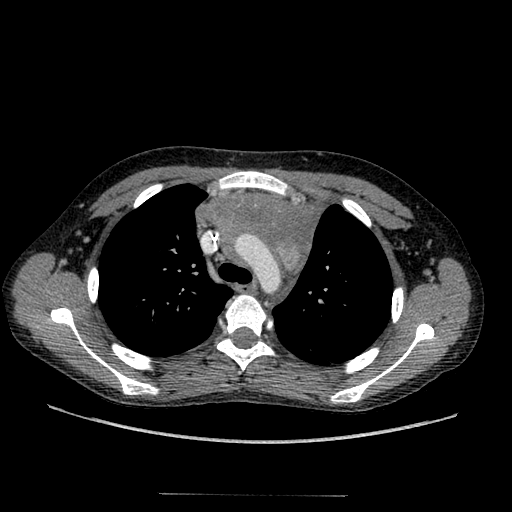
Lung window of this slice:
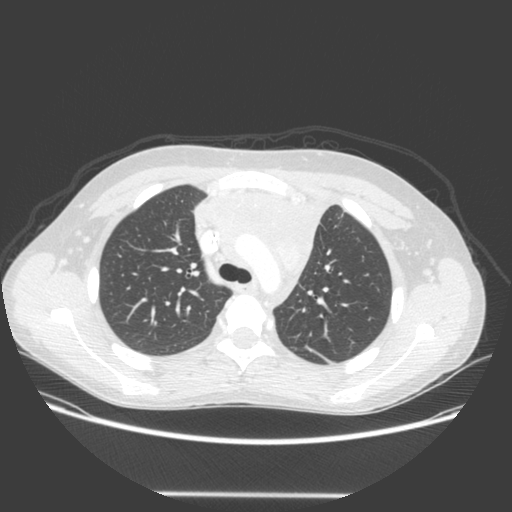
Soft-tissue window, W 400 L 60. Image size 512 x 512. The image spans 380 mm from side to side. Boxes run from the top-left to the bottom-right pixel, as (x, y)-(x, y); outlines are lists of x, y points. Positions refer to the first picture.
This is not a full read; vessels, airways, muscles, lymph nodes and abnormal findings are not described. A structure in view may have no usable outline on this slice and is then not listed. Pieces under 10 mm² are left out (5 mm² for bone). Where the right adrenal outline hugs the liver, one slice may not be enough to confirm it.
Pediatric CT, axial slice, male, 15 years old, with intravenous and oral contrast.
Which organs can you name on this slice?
Right lung, spinal canal, esophagus and left lung.
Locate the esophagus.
Outline (254, 280) (258, 289) (256, 294) (240, 293) (236, 290) (235, 286) (247, 285).
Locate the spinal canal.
Outline (243, 326) (247, 326) (251, 329) (254, 338) (247, 347) (242, 348) (237, 345) (233, 339) (233, 336) (235, 330).
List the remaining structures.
- Right lung: outline (183, 184) (190, 184) (205, 193) (193, 209) (195, 238) (207, 277) (214, 284) (227, 287) (231, 294) (215, 317) (210, 333) (202, 341) (178, 353) (149, 355) (129, 347) (108, 324) (98, 296) (100, 257) (112, 231) (125, 216) (153, 196) with a hole (170, 247) (174, 247) (177, 253) (168, 252)
- Left lung: outline (334, 205) (375, 237) (391, 275) (391, 302) (384, 327) (363, 350) (339, 362) (325, 357) (326, 363) (321, 364) (299, 357) (280, 340) (273, 310) (297, 284) (310, 257) (320, 219) with a hole (319, 297) (324, 300) (324, 306) (317, 302)
- Bones: outline (63, 307) (67, 308) (70, 311) (73, 323) (79, 337) (92, 352) (111, 368) (122, 375) (136, 381) (149, 384) (157, 391) (155, 393) (148, 392) (144, 395) (132, 395) (129, 393) (125, 393) (117, 376) (86, 350) (80, 343) (78, 337) (71, 327) (67, 324) (55, 322) (51, 318) (50, 314) (53, 309); outline (94, 268) (97, 271) (98, 285) (96, 298) (94, 301) (92, 301) (88, 294) (87, 281) (90, 271); outline (114, 344) (148, 358) (149, 367) (144, 369) (138, 369) (128, 365) (115, 354) (112, 348); outline (157, 184) (161, 185) (161, 188) (135, 207) (134, 202) (137, 197) (150, 186); outline (225, 339) (229, 339) (237, 348) (240, 349) (249, 349) (260, 341) (268, 346) (273, 353) (262, 354) (255, 357) (247, 364) (244, 369) (242, 369) (233, 358) (217, 348) (217, 345); outline (247, 171) (259, 172) (272, 176) (285, 184) (286, 187) (284, 189) (284, 192) (282, 194) (261, 187) (234, 187) (227, 192) (220, 189) (220, 180) (222, 178) (232, 173); outline (243, 295) (252, 297) (259, 304) (265, 315) (265, 318) (261, 323) (261, 330) (259, 335) (257, 335) (251, 328) (244, 325) (236, 328) (231, 333) (229, 333) (227, 330) (228, 320) (226, 317) (226, 313) (232, 303) (239, 296); (268, 321)-(271, 327); outline (421, 323) (425, 323) (433, 329) (434, 335) (431, 339) (420, 340) (394, 368) (371, 383) (363, 391) (360, 397) (353, 403) (344, 404) (332, 400) (332, 396) (337, 392) (362, 384) (378, 376) (392, 366) (407, 351) (415, 338) (416, 329); outline (344, 200) (351, 200) (355, 202) (369, 218) (370, 225) (364, 223) (348, 210) (343, 204); outline (373, 348) (376, 348) (378, 352) (370, 363) (361, 369) (353, 372) (348, 372) (346, 370) (347, 365) (350, 361); outline (398, 288) (401, 288) (403, 293) (403, 305) (399, 317) (396, 321) (394, 321) (392, 318) (392, 297) (394, 291)
- Skin surface: outline (171, 146) (260, 152) (335, 152) (371, 162) (400, 178) (451, 222) (481, 282) (481, 328) (467, 357) (457, 367) (414, 393) (362, 413) (328, 413) (243, 401) (167, 409) (132, 407) (103, 399) (39, 361) (18, 342) (12, 331) (1, 289) (8, 271) (99, 174) (140, 152)